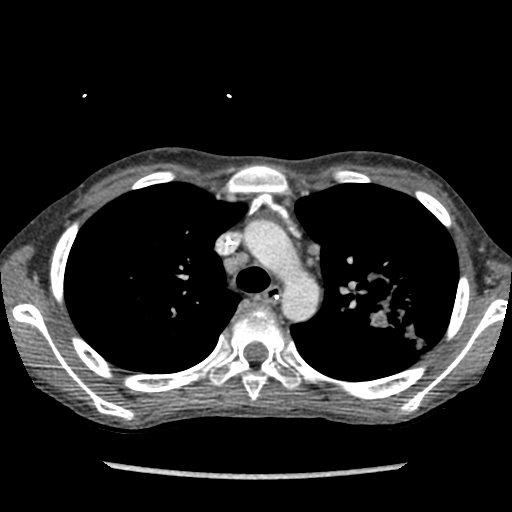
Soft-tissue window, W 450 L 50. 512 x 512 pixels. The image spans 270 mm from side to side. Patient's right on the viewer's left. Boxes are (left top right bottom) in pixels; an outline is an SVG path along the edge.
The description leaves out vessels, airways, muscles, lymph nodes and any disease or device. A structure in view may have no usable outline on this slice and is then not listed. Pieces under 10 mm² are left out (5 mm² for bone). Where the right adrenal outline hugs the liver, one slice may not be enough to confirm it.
Axial CT image, 12-year-old boy, contrast-enhanced.
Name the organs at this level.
Right lung, spinal canal, thymus, esophagus and left lung.
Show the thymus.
Outline M260 193L271 194L273 200L276 203L283 204L287 208L291 217L301 231L303 235L302 238L293 236L278 213L267 205L263 204L251 214L247 216L246 215L253 199Z.
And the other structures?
Right lung: outline M170 182L190 184L218 202L244 206V213L215 238L211 248L221 261L225 288L239 300L205 357L178 371L149 373L109 361L82 336L66 304L64 275L80 229L98 211L124 194Z with a hole M179 263L190 275L188 280L173 275L180 271L177 269Z
Spinal canal: (244 343 266 361)
Esophagus: (262 285 282 303)
Left lung: outline M341 184H376L416 200L447 231L457 255L455 296L447 326L439 340L429 347L426 340L417 334L414 324L407 323L403 326V337L413 340L417 351H423L400 371L360 381L337 379L314 368L300 354L290 330L294 324L307 322L318 313L326 291L320 260L322 246L309 235L294 207L301 198Z with a hole M372 270L383 273L398 285L388 315L394 328H373L368 324L367 316L378 308L375 303L381 294L385 296L389 292L390 287L379 279L369 284L365 276Z with a hole M351 279L359 282L358 289L364 287L369 292L357 297L358 304L353 310L341 312L339 309L352 297L342 296L337 287Z with a hole M398 307L406 310L401 324L396 317Z
Bones: outline M20 304H31L39 311L53 345L79 380L104 401L130 411L132 413L131 418L129 419L119 415L99 411L90 395L62 367L48 340L42 332L36 326L27 322L18 321L13 316L12 310Z; outline M74 225L77 226V230L65 261V266L63 270L62 291L60 299L58 300L54 295L52 289V260L56 246L61 237L70 227Z; outline M74 338L83 341L103 359L107 365L110 374L108 377L100 375L88 367L78 355L74 347Z; outline M258 311L271 315L283 341L286 344L292 342L299 356L311 368L332 380L368 382L417 368H423L422 374L405 389L381 398H363L339 383L319 378L306 379L301 373L297 375L298 383L288 387L262 370L268 349L261 341L253 340L243 349L248 368L230 376L221 385L210 383L209 376L216 367L214 365L204 375L164 391L134 390L125 384L132 376L174 374L197 365L211 354L221 335L228 343L231 342L237 323L247 319L249 324L255 325L259 319L253 314Z; outline M158 172H168L172 175V178L168 181L151 183L142 187H133L134 184L141 178Z; (228 166 286 192); (243 374 265 399); (337 171 369 181); outline M497 299H502L506 301V303L501 306L502 308H504L502 318L500 320L492 322L478 334L463 357L445 376L427 391L415 409H402V407L405 404L419 392L423 391L443 373L461 353L484 316L486 310L491 303Z; outline M417 192H423L428 194L443 206L450 219L449 225L444 224L419 200L416 195Z; outline M462 278H465L468 284L469 294L467 308L459 328L449 338L448 330L456 299L458 284Z
Skin surface: outline M164 147L280 158L374 151L408 158L435 172L460 196L491 238L511 256L510 303L479 378L468 389L427 413L390 425H357L321 419L215 417L177 421L146 429H119L90 421L55 401L34 382L16 345L1 301V246L97 170L126 156Z